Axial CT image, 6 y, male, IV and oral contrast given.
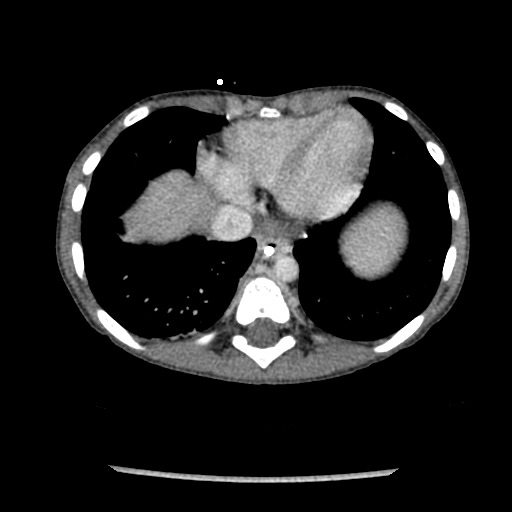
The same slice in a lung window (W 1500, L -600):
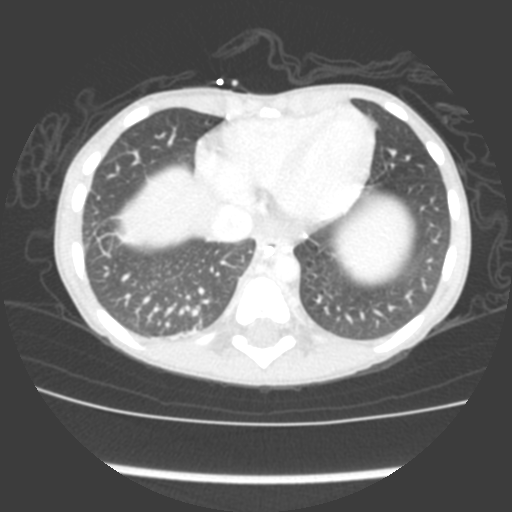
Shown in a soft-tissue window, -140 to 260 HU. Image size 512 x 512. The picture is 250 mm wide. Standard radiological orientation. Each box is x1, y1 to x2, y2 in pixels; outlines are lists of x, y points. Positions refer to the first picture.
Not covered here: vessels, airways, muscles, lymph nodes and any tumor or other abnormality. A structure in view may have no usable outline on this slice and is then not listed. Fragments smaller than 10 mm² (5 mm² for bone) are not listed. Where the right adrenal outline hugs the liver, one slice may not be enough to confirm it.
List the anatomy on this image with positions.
Right lung: outline [181, 107, 221, 116, 224, 120, 198, 139, 195, 165, 191, 170, 183, 165, 173, 165, 146, 179, 142, 188, 116, 216, 119, 228, 115, 234, 122, 243, 137, 248, 163, 248, 189, 238, 232, 243, 249, 238, 255, 242, 255, 248, 249, 264, 237, 278, 229, 302, 211, 324, 194, 326, 172, 335, 147, 337, 125, 327, 96, 298, 84, 262, 82, 214, 94, 172, 116, 139, 126, 129, 158, 110] with a hole [186, 305, 191, 308, 198, 306, 198, 314, 193, 316, 188, 311, 180, 314, 179, 310]. Liver: outline [178, 167, 189, 173, 203, 190, 211, 206, 203, 226, 191, 235, 156, 244, 141, 245, 123, 239, 119, 230, 119, 219, 123, 211, 155, 176]; outline [378, 198, 389, 199, 401, 208, 409, 223, 410, 235, 407, 247, 396, 265, 378, 279, 365, 280, 356, 276, 345, 265, 337, 249, 337, 239, 342, 227, 361, 209]. Heart at outline [339, 105, 350, 106, 369, 120, 372, 145, 357, 198, 333, 219, 305, 222, 256, 211, 224, 197, 198, 170, 196, 153, 199, 143, 225, 126, 244, 121, 308, 116]. The spinal canal is at outline [257, 318, 267, 318, 275, 323, 279, 329, 279, 338, 270, 347, 256, 347, 250, 342, 248, 338, 247, 330, 251, 323]. The esophagus is at outline [267, 237, 272, 237, 279, 240, 284, 247, 281, 256, 273, 261, 267, 261, 260, 257, 260, 245, 262, 241]. The left lung is at outline [353, 98, 375, 102, 411, 127, 441, 172, 449, 211, 449, 245, 429, 302, 398, 329, 375, 339, 341, 337, 322, 328, 308, 315, 300, 301, 300, 264, 294, 255, 297, 244, 334, 221, 338, 225, 333, 237, 333, 255, 358, 282, 377, 284, 392, 278, 408, 255, 414, 227, 406, 209, 392, 197, 364, 190, 370, 174, 376, 124, 351, 103]. Bones at x1=71 y1=184 x2=86 y2=210; x1=72 y1=243 x2=83 y2=277; x1=83 y1=152 x2=100 y2=174; outline [100, 310, 105, 312, 121, 326, 139, 347, 132, 347, 112, 334, 99, 320, 98, 311]; x1=124 y1=107 x2=147 y2=125; x1=197 y1=335 x2=210 y2=345; outline [237, 335, 242, 336, 246, 340, 248, 345, 260, 349, 273, 347, 282, 338, 286, 336, 290, 336, 294, 340, 294, 344, 274, 358, 265, 367, 262, 367, 245, 352, 240, 350, 233, 344, 233, 339]; outline [256, 278, 266, 278, 271, 280, 280, 289, 280, 293, 289, 313, 287, 320, 284, 322, 277, 322, 267, 316, 256, 317, 253, 321, 246, 324, 240, 323, 237, 320, 236, 315, 238, 306, 244, 293, 244, 289]; x1=260 y1=108 x2=279 y2=117; outline [418, 316, 422, 317, 422, 321, 412, 334, 387, 351, 376, 351, 375, 349, 378, 346, 391, 339, 403, 327]; x1=386 y1=102 x2=407 y2=119; x1=427 y1=142 x2=443 y2=163; x1=443 y1=247 x2=456 y2=280; x1=448 y1=190 x2=459 y2=219. Skin surface: outline [316, 86, 349, 86, 390, 98, 422, 124, 443, 147, 461, 190, 469, 236, 463, 282, 445, 314, 416, 341, 376, 363, 339, 377, 289, 385, 234, 383, 161, 367, 129, 353, 93, 327, 68, 290, 56, 257, 56, 220, 60, 198, 70, 167, 82, 149, 123, 112, 154, 96, 204, 88, 247, 95, 276, 95].